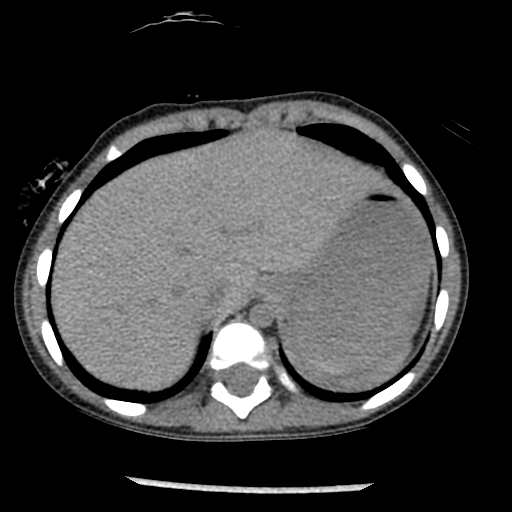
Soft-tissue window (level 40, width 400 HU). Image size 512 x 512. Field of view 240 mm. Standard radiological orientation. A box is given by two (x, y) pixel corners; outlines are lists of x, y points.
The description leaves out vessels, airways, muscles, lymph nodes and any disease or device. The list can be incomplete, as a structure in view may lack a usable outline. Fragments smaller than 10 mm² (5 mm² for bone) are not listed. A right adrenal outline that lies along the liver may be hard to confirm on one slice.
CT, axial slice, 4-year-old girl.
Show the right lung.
Outline (207, 338) (208, 345) (203, 360) (193, 376) (180, 389) (170, 395) (150, 401) (127, 401) (125, 399) (107, 397) (98, 393) (77, 377) (70, 368) (64, 354) (65, 349) (86, 373) (102, 384) (117, 388) (119, 390) (153, 394) (169, 390) (186, 377) (195, 364) (200, 353) (200, 347); outline (211, 130) (223, 131) (224, 134) (209, 141) (164, 151) (146, 157) (121, 170) (82, 199) (92, 181) (105, 167) (144, 140) (170, 134) (208, 132).
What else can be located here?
Vertebral canal: (225, 365)-(255, 395)
Left lung: outline (293, 371) (308, 384) (326, 392) (332, 392) (334, 394) (365, 394) (361, 397) (350, 399) (348, 401) (331, 401) (328, 399) (323, 399) (311, 393) (301, 385) (296, 379); outline (312, 124) (339, 124) (341, 126) (348, 126) (378, 144) (393, 159) (406, 180) (422, 197) (431, 219) (433, 230) (431, 231) (420, 208) (388, 174) (383, 165) (348, 153) (320, 139) (305, 135) (300, 131) (305, 126)
Esophagus: (256, 273)-(284, 301)
Liver: outline (252, 127) (276, 128) (305, 136) (381, 171) (385, 178) (382, 182) (368, 185) (350, 201) (309, 261) (297, 267) (259, 274) (243, 305) (219, 315) (205, 327) (191, 361) (176, 380) (159, 389) (139, 390) (99, 378) (68, 348) (52, 308) (54, 266) (69, 225) (94, 194) (133, 166)
Spleen: outline (408, 343) (411, 343) (413, 346) (410, 353) (396, 371) (387, 379) (376, 385) (360, 389) (343, 387) (344, 382) (376, 368)
Stomach: outline (389, 182) (411, 201) (429, 235) (432, 266) (421, 321) (417, 331) (379, 363) (327, 389) (302, 375) (284, 349) (277, 318) (277, 309) (286, 299) (287, 279) (284, 273) (312, 263) (355, 199) (367, 188)
Bone: (37, 249)-(51, 285); (42, 321)-(61, 364); (59, 190)-(80, 221); (106, 400)-(144, 416); (108, 147)-(120, 159); (210, 323)-(267, 369); outline (262, 377) (265, 378) (270, 388) (269, 395) (265, 399) (256, 404) (243, 418) (238, 416) (229, 406) (216, 399) (212, 395) (212, 387) (219, 382) (229, 394) (239, 398) (247, 397) (253, 393) (254, 388) (260, 378); (279, 371)-(295, 391); outline (409, 373) (413, 374) (413, 377) (408, 385) (400, 393) (386, 402) (375, 407) (364, 408) (364, 405) (376, 394) (388, 388); (404, 165)-(426, 193); (435, 290)-(448, 328); (436, 227)-(448, 256)
Body surface (skin): outline (286, 92) (327, 92) (372, 110) (407, 141) (443, 191) (465, 243) (469, 285) (457, 334) (439, 370) (414, 397) (384, 417) (354, 431) (305, 439) (170, 439) (111, 425) (71, 405) (36, 370) (20, 337) (14, 313) (16, 268) (38, 211) (91, 150) (100, 135) (121, 118) (164, 102) (247, 99)